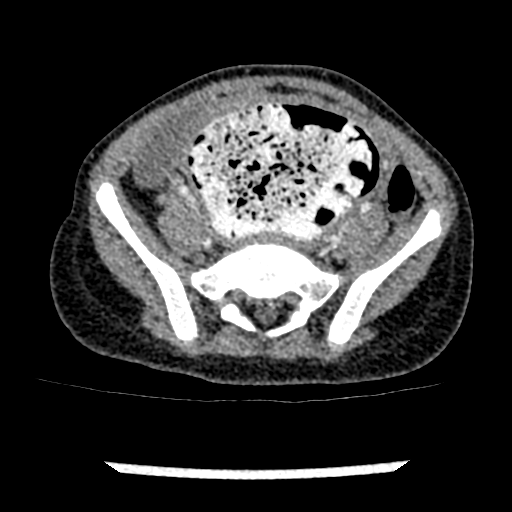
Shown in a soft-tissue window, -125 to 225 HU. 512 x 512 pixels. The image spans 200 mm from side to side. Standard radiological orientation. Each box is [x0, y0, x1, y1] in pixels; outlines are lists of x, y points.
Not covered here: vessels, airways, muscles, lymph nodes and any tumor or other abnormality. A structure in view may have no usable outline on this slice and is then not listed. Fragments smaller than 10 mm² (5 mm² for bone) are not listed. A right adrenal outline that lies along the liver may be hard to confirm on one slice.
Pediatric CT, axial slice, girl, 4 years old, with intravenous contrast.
Structures:
Urinary bladder: outline 254,89 263,89 268,92 230,103 212,112 192,128 177,154 169,175 162,183 146,187 135,180 133,163 138,148 151,128 161,119 200,102; 5.7 cm²
Rectum: outline 260,97 300,98 335,107 366,126 379,144 382,168 375,191 324,236 310,244 298,245 270,238 221,243 209,230 186,175 183,150 192,131 214,113; 35.6 cm²
Small intestine: [384, 159, 417, 221]; 2.5 cm²
Bones: outline 106,182 112,186 124,217 139,240 149,252 177,274 196,325 196,335 190,340 181,339 176,335 158,282 137,252 100,208 96,193 100,186; outline 254,244 286,247 304,256 320,271 338,277 338,286 309,313 302,325 279,335 270,336 267,333 287,324 300,309 303,298 298,293 289,290 275,297 254,297 237,287 228,289 219,299 211,299 191,282 193,273 206,270 226,256; [221, 304, 254, 330]; outline 432,209 439,214 440,233 405,258 375,288 361,312 358,324 346,341 341,344 330,341 328,338 330,326 351,285 362,274 379,267 393,257 412,238
Skin surface: outline 263,63 318,66 356,80 385,101 430,142 459,177 473,223 470,294 463,318 451,340 436,357 419,369 391,379 348,385 224,385 106,357 81,344 62,322 50,287 51,253 68,211 78,172 92,148 136,110 192,78 225,67